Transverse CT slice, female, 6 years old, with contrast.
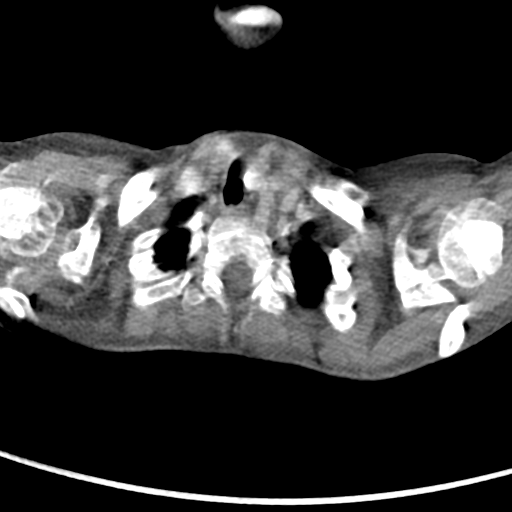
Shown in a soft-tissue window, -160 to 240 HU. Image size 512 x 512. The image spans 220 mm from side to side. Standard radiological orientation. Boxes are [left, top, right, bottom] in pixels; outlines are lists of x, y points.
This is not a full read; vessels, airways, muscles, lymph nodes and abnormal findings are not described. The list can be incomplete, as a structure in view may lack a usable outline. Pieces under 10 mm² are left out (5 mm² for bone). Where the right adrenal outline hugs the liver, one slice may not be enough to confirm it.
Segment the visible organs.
Right lung at [156, 230, 187, 266]. Vertebral canal at [222, 263, 251, 291]. The esophagus is at [224, 206, 248, 222]. Left lung: [292, 244, 329, 302]. The bone is at outline 7,187 33,188 36,190 43,202 41,207 47,210 52,219 51,234 45,244 37,251 12,249 8,244 9,239 1,235 0,194 1,188; [0, 288, 25, 315]; outline 90,221 90,227 93,231 97,232 98,240 87,271 85,273 78,273 69,269 63,269 59,264 61,256 67,252 74,250 77,247 80,241 80,229; [118, 172, 155, 224]; [130, 230, 161, 281]; outline 186,275 188,275 189,277 185,287 183,290 173,295 163,297 146,305 140,305 134,299 136,290 138,288 150,287 161,281 173,278 180,278; outline 197,214 201,215 198,229 205,236 212,230 221,232 238,223 248,233 267,239 265,250 271,259 269,271 271,277 276,281 279,271 284,266 292,287 291,290 280,291 277,294 282,303 279,309 271,311 261,305 260,300 253,294 256,287 253,270 237,255 228,258 219,269 218,277 221,284 219,293 212,295 205,289 203,280 204,261 208,251 207,240 204,238 196,250 191,248 194,230 190,222; [235, 10, 267, 23]; outline 315,187 323,188 334,194 344,194 351,200 358,202 362,210 361,228 358,229 318,201 312,192; [326, 250, 354, 330]; outline 398,241 403,243 403,252 408,261 416,269 425,270 433,277 437,278 439,284 452,296 450,301 410,307 404,305 396,283 394,271 395,261 400,253 397,246; outline 467,210 470,211 473,219 493,222 501,230 499,263 493,272 486,274 474,285 461,285 444,277 439,255 439,243 454,223 449,215 459,216; [440, 305, 468, 354]. Body surface (skin): outline 232,127 270,130 349,165 428,152 475,158 491,158 510,152 510,326 456,355 411,373 384,381 354,383 331,380 290,367 228,357 92,353 46,341 1,322 1,140 55,131 82,131 161,146; outline 223,0 269,1 279,17 280,24 276,35 268,43 256,48 243,48 232,44 221,33 216,21 217,1.